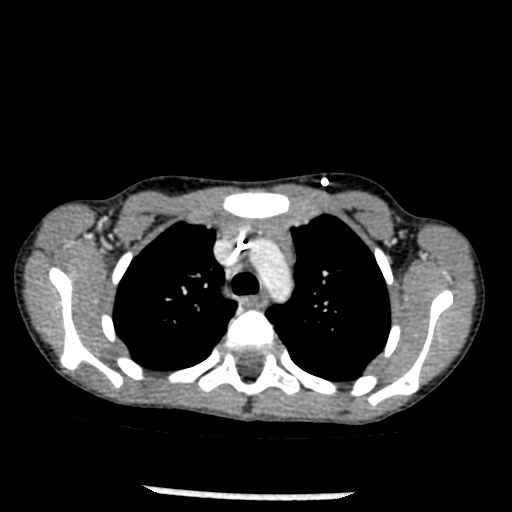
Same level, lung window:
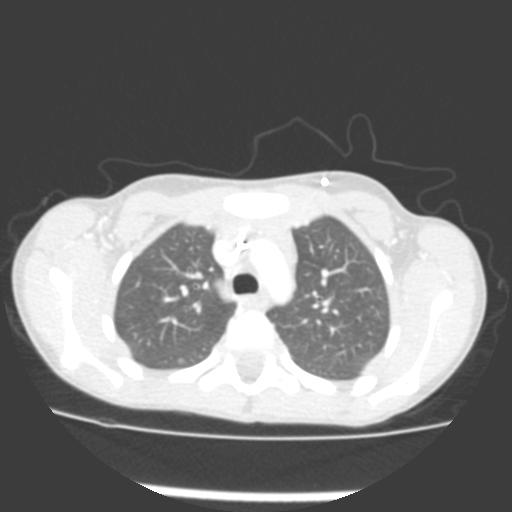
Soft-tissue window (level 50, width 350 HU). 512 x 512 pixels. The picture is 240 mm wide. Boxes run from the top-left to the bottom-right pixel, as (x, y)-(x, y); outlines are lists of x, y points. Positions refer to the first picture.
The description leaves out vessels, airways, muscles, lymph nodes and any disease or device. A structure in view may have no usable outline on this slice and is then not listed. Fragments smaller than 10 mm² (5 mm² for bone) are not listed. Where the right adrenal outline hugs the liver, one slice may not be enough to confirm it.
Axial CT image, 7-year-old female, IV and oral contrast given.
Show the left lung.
Outline (323, 215) (340, 220) (367, 247) (379, 268) (389, 301) (389, 331) (383, 347) (357, 377) (348, 380) (326, 379) (297, 365) (266, 315) (272, 306) (287, 302) (295, 288) (297, 255) (292, 229) (307, 225).
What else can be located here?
- Right lung: outline (181, 222) (203, 226) (213, 232) (211, 251) (223, 271) (217, 287) (224, 299) (235, 303) (235, 310) (224, 333) (204, 359) (178, 369) (151, 369) (132, 357) (116, 332) (116, 294) (131, 262) (168, 228)
- Spinal canal: outline (246, 351) (253, 351) (256, 353) (262, 362) (262, 368) (259, 374) (249, 379) (245, 378) (238, 371) (237, 368) (238, 358) (242, 353)
- Esophagus: (251, 292)-(268, 306)
- Skeleton: outline (52, 268) (58, 269) (70, 280) (72, 288) (70, 304) (71, 320) (78, 339) (97, 360) (121, 377) (122, 383) (118, 387) (116, 387) (99, 368) (88, 361) (81, 360) (73, 369) (69, 369) (62, 363) (61, 358) (64, 353) (65, 340) (63, 308) (61, 304) (61, 296) (49, 278) (49, 272); (102, 315)-(114, 340); (112, 253)-(131, 283); (118, 358)-(141, 379); outline (214, 350) (216, 350) (219, 354) (218, 360) (193, 380) (188, 382) (171, 381) (170, 376) (172, 374) (187, 368) (191, 368) (203, 362) (212, 354); outline (284, 351) (297, 367) (312, 376) (329, 382) (334, 386) (334, 391) (329, 394) (316, 391) (304, 385) (299, 379) (297, 380) (297, 391) (291, 394) (277, 386) (268, 386) (256, 393) (249, 394) (238, 390) (228, 382) (218, 384) (208, 391) (199, 385) (199, 381) (204, 376) (224, 362) (227, 354) (230, 354) (233, 358) (239, 379) (246, 385) (256, 382) (263, 371) (266, 357) (269, 354) (274, 357) (275, 363) (279, 368) (292, 376) (293, 374) (281, 362) (281, 356); outline (242, 193) (279, 194) (287, 198) (289, 202) (288, 208) (284, 212) (266, 217) (245, 217) (236, 215) (224, 207) (224, 203) (227, 197); outline (251, 310) (262, 314) (271, 326) (271, 342) (259, 346) (251, 344) (241, 346) (235, 345) (232, 347) (228, 346) (228, 331) (230, 326) (242, 314); (352, 376)-(376, 395); outline (445, 290) (452, 294) (452, 302) (440, 313) (436, 320) (429, 347) (419, 371) (417, 389) (409, 394) (394, 394) (385, 397) (375, 405) (372, 405) (368, 399) (373, 394) (402, 377) (409, 371) (419, 357) (428, 336) (431, 304) (435, 298); (375, 249)-(392, 283); (385, 326)-(399, 356)
- Outer skin contour: outline (324, 172) (349, 173) (372, 180) (411, 212) (453, 226) (467, 239) (479, 262) (484, 303) (473, 341) (453, 371) (430, 393) (406, 409) (375, 423) (343, 426) (248, 422) (188, 411) (131, 407) (97, 397) (66, 380) (47, 362) (29, 335) (16, 301) (14, 265) (32, 229) (61, 204) (102, 198) (142, 180) (165, 175) (265, 180)